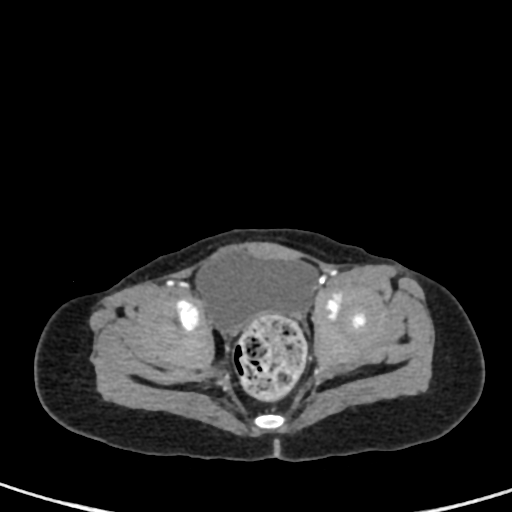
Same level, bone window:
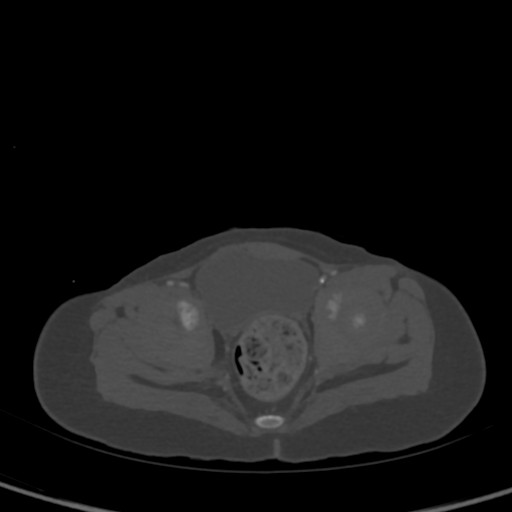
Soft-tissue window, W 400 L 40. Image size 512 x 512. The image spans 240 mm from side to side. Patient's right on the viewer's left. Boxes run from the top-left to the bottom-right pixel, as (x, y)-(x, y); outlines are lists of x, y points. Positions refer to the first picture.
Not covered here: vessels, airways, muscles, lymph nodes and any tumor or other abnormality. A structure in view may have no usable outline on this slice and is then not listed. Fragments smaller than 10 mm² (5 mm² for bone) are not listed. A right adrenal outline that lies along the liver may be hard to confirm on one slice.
CT, axial slice, boy aged 3, with contrast.
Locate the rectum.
Outline (268, 314) (292, 318) (307, 343) (306, 363) (301, 377) (287, 395) (274, 402) (262, 401) (247, 394) (240, 384) (231, 359) (232, 348) (244, 327) (253, 319).
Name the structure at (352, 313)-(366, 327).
Left femoral head.
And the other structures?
Urinary bladder: outline (232, 249) (244, 249) (267, 259) (298, 259) (314, 266) (317, 278) (306, 314) (297, 319) (272, 312) (253, 317) (228, 330) (215, 326) (196, 286) (196, 273) (206, 262)
Other bones: (178, 301)-(197, 329); (256, 415)-(283, 427); (328, 300)-(337, 317)
Skin surface: outline (243, 228) (292, 228) (322, 234) (393, 260) (445, 287) (468, 316) (483, 355) (483, 386) (471, 410) (450, 431) (420, 445) (299, 463) (199, 460) (125, 451) (70, 431) (46, 411) (36, 391) (34, 357) (42, 330) (59, 307) (76, 297) (107, 288) (165, 254) (212, 235)